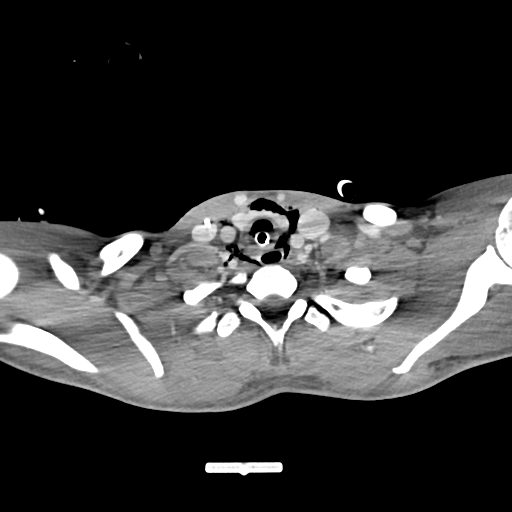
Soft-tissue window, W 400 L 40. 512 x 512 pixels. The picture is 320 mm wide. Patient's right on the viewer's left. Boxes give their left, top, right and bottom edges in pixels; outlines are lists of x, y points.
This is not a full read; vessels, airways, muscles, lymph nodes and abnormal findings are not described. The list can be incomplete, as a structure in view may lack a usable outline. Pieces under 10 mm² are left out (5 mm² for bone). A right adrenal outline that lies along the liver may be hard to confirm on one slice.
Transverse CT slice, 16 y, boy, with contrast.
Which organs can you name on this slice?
Right lung, esophagus and spinal canal.
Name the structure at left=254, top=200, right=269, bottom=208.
Right lung.
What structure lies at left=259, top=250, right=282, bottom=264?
Esophagus.
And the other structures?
- Spinal canal: left=261, top=294, right=286, bottom=322
- Bones: left=0, top=254, right=18, bottom=297; outline (16, 324) (33, 326) (50, 333) (85, 358) (96, 368) (97, 371) (90, 372) (80, 370) (68, 365) (52, 355) (36, 349) (1, 341) (1, 335) (9, 334); outline (52, 254) (55, 254) (73, 270) (78, 280) (77, 289) (68, 288) (59, 280) (50, 262) (50, 256); outline (126, 235) (139, 235) (142, 239) (141, 246) (120, 267) (108, 274) (103, 275) (102, 270) (104, 261) (100, 256) (101, 251) (108, 244); outline (117, 312) (126, 315) (135, 325) (138, 333) (154, 349) (163, 368) (163, 373) (159, 377) (156, 377) (151, 364) (117, 317); outline (213, 282) (220, 284) (196, 304) (192, 305) (186, 303) (184, 300) (184, 294) (187, 290) (192, 290) (201, 283); left=196, top=312, right=216, bottom=332; left=217, top=313, right=239, bottom=337; left=232, top=273, right=245, bottom=282; outline (299, 299) (305, 301) (305, 309) (299, 317) (294, 319) (290, 323) (283, 334) (281, 343) (278, 342) (276, 344) (260, 324) (245, 317) (239, 310) (241, 300) (249, 302) (259, 312) (261, 318) (271, 328) (277, 331) (282, 328) (285, 321) (288, 318) (288, 312) (290, 308); left=246, top=266, right=296, bottom=299; outline (310, 308) (314, 308) (328, 320) (327, 328) (325, 330) (321, 330) (305, 319); outline (321, 294) (328, 295) (350, 304) (383, 301) (394, 297) (396, 298) (396, 304) (392, 312) (378, 324) (368, 328) (352, 327) (346, 326) (337, 320) (316, 301) (316, 296); left=345, top=266, right=370, bottom=284; left=363, top=205, right=395, bottom=226; outline (510, 198) (511, 259) (510, 265) (503, 262) (510, 267) (510, 284) (493, 283) (487, 290) (484, 304) (474, 314) (420, 355) (406, 372) (396, 373) (392, 370) (393, 368) (398, 367) (418, 343) (452, 315) (460, 300) (470, 266) (486, 251) (487, 247) (492, 246) (496, 255) (502, 261) (504, 260) (496, 245) (496, 230) (499, 225) (499, 216)
- Skin surface: outline (509, 173) (510, 358) (472, 367) (426, 389) (400, 397) (359, 400) (282, 393) (238, 409) (204, 413) (139, 407) (1, 363) (1, 220) (30, 219) (46, 228) (59, 223) (102, 235) (115, 235) (167, 228) (196, 205) (227, 192) (297, 190) (321, 194) (344, 203) (409, 205) (466, 182)